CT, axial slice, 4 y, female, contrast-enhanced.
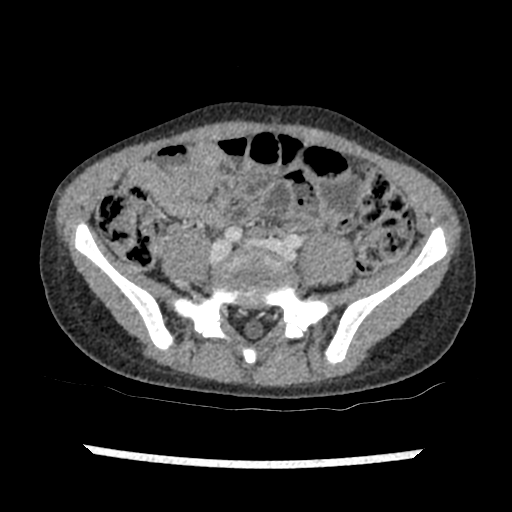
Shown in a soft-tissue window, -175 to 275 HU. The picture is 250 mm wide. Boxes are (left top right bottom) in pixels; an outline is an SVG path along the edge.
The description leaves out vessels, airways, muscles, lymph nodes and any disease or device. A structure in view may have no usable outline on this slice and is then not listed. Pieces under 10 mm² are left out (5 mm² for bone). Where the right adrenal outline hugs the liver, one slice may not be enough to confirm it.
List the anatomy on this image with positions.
[{"structure": "small intestine", "location": ["outline M259 130L282 131L334 148L347 156L352 170L359 174L357 228L353 233L304 231L277 237H255L239 224L216 231L202 220L168 214L145 184L125 178L130 167L147 159L162 146L226 138Z"]},
{"structure": "large intestine", "location": ["outline M123 181L144 186L152 194L161 211L163 231L159 263L148 273L133 269L120 260L104 242L95 225V210L100 198L113 185Z", "outline M361 162L374 165L399 188L411 207L415 222L413 239L407 253L395 263L364 276L357 273L354 257V238L360 228Z"]},
{"structure": "skeleton", "location": ["outline M81 223L87 227L95 244L109 264L126 279L145 290L154 299L161 314L163 325L172 337V341L166 349L159 348L152 341L139 311L121 289L99 266L75 247V232Z", "outline M218 290L232 293L237 292V295L233 301L223 302L219 307V327L224 334V337H205L194 328V321L189 316L181 314L176 309L174 304L177 300L183 299L193 304L199 305L205 300L210 299L214 292Z", "(243 349 255 363)", "outline M284 287L291 288L295 296L300 301H322L328 309L326 313L316 322L309 324L299 337H287L285 335L286 323L283 319V308L279 305L270 304L265 301V297L270 292H274Z", "outline M438 227L441 228L444 234L447 248L445 255L376 305L357 327L344 358L339 362L331 363L327 358L326 351L349 305L383 289L403 275L420 254L432 231Z"]},
{"structure": "outer skin contour", "location": ["outline M235 101L310 105L342 114L426 165L455 193L465 211L471 233L475 285L471 306L461 329L446 352L432 365L397 383L347 395L291 400L240 398L159 387L129 379L87 356L60 327L42 284L40 246L48 208L61 182L85 160L121 140L198 108Z"]}]